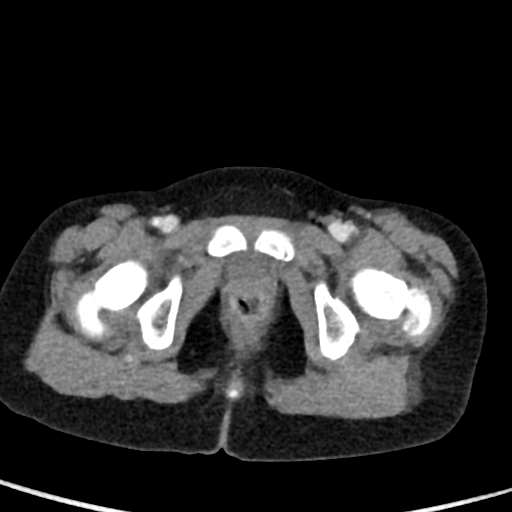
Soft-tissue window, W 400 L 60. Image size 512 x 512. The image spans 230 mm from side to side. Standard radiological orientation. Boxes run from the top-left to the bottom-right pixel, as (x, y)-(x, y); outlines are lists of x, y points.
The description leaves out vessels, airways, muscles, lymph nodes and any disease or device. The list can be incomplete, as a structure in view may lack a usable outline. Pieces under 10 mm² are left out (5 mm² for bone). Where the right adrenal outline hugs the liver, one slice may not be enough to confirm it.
Axial CT, girl, 5 years old, contrast given.
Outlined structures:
Right proximal femur at outline (131, 260) (142, 263) (147, 270) (145, 290) (131, 303) (119, 310) (106, 311) (101, 309) (98, 312) (98, 318) (108, 324) (113, 333) (102, 340) (89, 339) (81, 332) (76, 322) (74, 313) (76, 300) (92, 290) (97, 281) (112, 268). Urinary bladder: (224, 251)-(269, 278). Rectum: (227, 284)-(271, 329). Left proximal femur: outline (368, 267) (403, 280) (408, 288) (419, 287) (427, 292) (431, 303) (431, 319) (422, 334) (409, 336) (402, 332) (401, 328) (407, 314) (405, 309) (400, 318) (396, 320) (371, 317) (361, 310) (350, 289) (349, 279) (356, 272). Other bones at (137, 277)-(181, 349); (208, 226)-(246, 256); (229, 390)-(237, 396); (255, 230)-(293, 260); (315, 284)-(358, 359). The outer skin contour is at outline (228, 166) (283, 168) (351, 194) (411, 202) (447, 217) (467, 235) (480, 258) (487, 283) (487, 327) (467, 406) (447, 434) (424, 445) (375, 455) (266, 463) (224, 455) (125, 449) (62, 433) (1, 407) (1, 275) (35, 228) (51, 212) (78, 198) (118, 190) (154, 188) (198, 172).